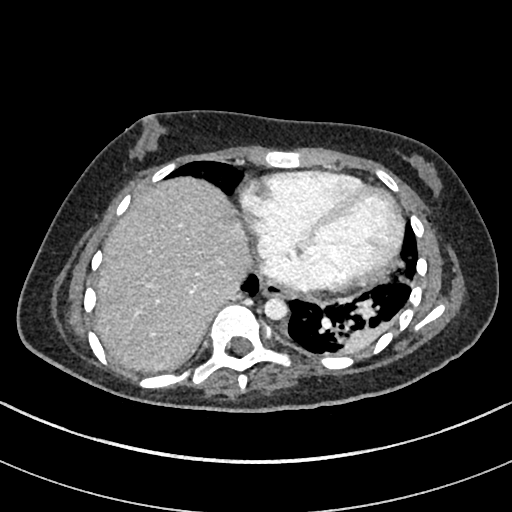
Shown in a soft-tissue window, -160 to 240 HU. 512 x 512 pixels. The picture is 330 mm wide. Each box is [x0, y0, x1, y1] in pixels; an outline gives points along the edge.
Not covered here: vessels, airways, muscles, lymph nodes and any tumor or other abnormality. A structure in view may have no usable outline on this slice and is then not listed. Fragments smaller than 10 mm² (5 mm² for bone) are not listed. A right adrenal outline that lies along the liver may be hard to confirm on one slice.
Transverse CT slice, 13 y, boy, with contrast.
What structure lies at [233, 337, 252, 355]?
Vertebral canal.
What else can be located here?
- Right lung: outline 191,162 219,162 222,164 227,164 236,169 240,173 240,177 232,190 228,193 219,185 207,179 202,172 198,176 191,174 175,174 175,172 179,168
- Left lung: outline 293,300 315,304 323,310 329,307 351,305 353,309 349,314 351,316 359,316 363,323 358,325 351,317 334,322 328,316 324,315 320,321 319,331 321,333 331,333 339,347 335,351 315,353 294,341 288,332 291,313 290,302; outline 395,278 403,280 410,289 406,301 399,310 389,319 383,320 375,325 371,325 370,319 376,315 379,307 374,304 373,300 370,297 362,298 362,296 375,287 387,283; [401, 228, 417, 277]
- Heart: outline 304,167 339,168 364,174 381,183 396,199 404,216 401,246 393,262 373,281 345,293 313,296 291,290 269,277 260,266 239,210 239,189 248,178 259,172
- Esophagus: [263, 283, 285, 296]
- Liver: outline 182,177 206,182 230,201 245,232 252,266 237,281 233,292 215,309 197,347 184,362 163,370 136,369 110,353 97,328 96,284 103,249 110,232 135,201 156,185
- Bone: [84, 288, 95, 311]; outline 90,332 96,336 102,347 106,362 105,363 103,363 97,357 90,345; [92, 251, 101, 269]; [116, 195, 130, 214]; outline 186,372 187,374 183,379 168,384 166,386 144,387 140,384 146,378 161,375 172,375 178,377; [152, 164, 174, 181]; outline 236,305 246,308 253,315 258,325 258,336 262,347 286,356 289,364 262,360 242,370 221,366 199,383 195,383 193,377 196,370 213,356 214,341 211,334 212,326 218,314 228,306 with a hole 233,335 246,337 253,344 254,349 240,359 226,355 224,347; [238, 375, 246, 388]; [266, 152, 299, 167]; [322, 357, 352, 369]; [374, 333, 392, 353]; [377, 171, 397, 190]; [399, 309, 412, 329]; [410, 287, 421, 306]; [411, 216, 423, 236]; outline 439,305 442,305 444,307 441,314 435,319 429,321 416,329 416,325; [416, 258, 426, 275]
- Body surface (skin): outline 184,110 221,110 288,120 363,125 407,136 436,152 468,192 495,251 499,279 497,303 477,340 440,369 398,391 343,405 257,414 176,409 131,401 84,383 37,357 20,337 16,313 28,271 61,204 90,163 128,127 151,114